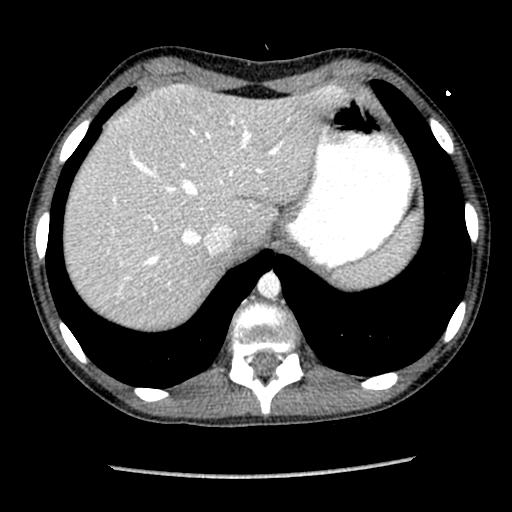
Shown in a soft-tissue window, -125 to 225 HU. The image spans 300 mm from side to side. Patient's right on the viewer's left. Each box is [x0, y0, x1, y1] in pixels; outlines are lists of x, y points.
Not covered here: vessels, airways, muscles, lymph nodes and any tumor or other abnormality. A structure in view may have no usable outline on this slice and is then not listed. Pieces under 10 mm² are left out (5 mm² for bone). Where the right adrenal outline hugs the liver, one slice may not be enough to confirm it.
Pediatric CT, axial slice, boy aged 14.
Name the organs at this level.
Right lung, liver, vertebral canal, left lung, stomach and spleen.
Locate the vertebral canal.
At [249, 350, 280, 375].
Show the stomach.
Outline 331,85 360,92 384,112 414,162 416,182 405,212 385,241 363,257 331,271 323,271 282,238 277,223 307,185 324,111 320,93; area 54.9 cm².
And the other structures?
Right lung: outline 126,89 130,89 131,94 101,124 97,137 71,179 63,205 63,267 71,287 85,306 99,318 125,330 163,334 186,324 231,270 265,250 273,254 273,265 257,278 231,314 223,341 210,363 198,373 167,387 132,385 99,367 86,354 60,315 46,269 52,200 62,170 100,111; area 46.1 cm²
Liver: outline 173,83 261,100 312,91 322,101 322,113 305,184 294,200 279,208 265,236 222,273 184,322 166,330 138,330 104,317 75,290 65,264 63,219 74,180 101,133 142,95; area 151.7 cm²
Left lung: outline 374,80 391,85 413,105 447,155 463,201 463,221 469,238 469,266 461,298 427,350 406,365 362,375 331,367 318,356 284,296 274,263 277,256 285,256 336,292 353,296 395,280 419,254 426,234 422,174 404,134 372,86; area 69.9 cm²
Spleen: outline 416,212 419,212 420,220 419,241 409,262 393,278 373,287 356,290 346,289 335,281 335,272 359,262 383,248 409,215; area 9.8 cm²
Bone: [36, 214, 48, 257]; outline 85,121 87,122 87,128 83,137 70,155 64,160 62,160 60,158 60,154 65,141 69,135 81,123; outline 60,324 63,324 72,334 83,353 85,361 81,361 77,358 69,348 62,335; [135, 388, 167, 401]; outline 237,342 241,345 268,342 285,344 287,346 283,351 276,351 272,347 267,346 262,347 242,357 253,370 252,379 258,380 264,387 272,380 276,380 279,377 275,372 276,368 288,356 295,354 298,358 302,374 299,379 286,384 272,396 267,413 262,411 260,401 251,388 234,381 230,377 232,361 235,354 234,346; outline 257,305 261,308 275,310 274,318 276,320 269,320 265,322 262,321 260,323 253,323 250,325 247,322 245,323 245,325 243,323 239,324 237,320 241,317 242,314 245,313 247,310 248,311 253,307 254,308; [362, 373, 396, 390]; outline 432,120 436,121 449,136 452,143 452,150 450,152 447,151 439,143 434,135 431,125; outline 461,303 464,304 464,314 461,323 453,336 450,339 446,340 445,337 448,324 456,309; [465, 204, 478, 240]
Body surface (skin): outline 157,46 184,46 255,60 292,58 332,48 370,50 397,65 451,122 471,157 487,199 489,260 479,309 465,341 452,359 422,388 392,407 348,419 300,425 196,427 151,423 131,417 98,397 65,366 48,340 30,291 23,248 28,202 50,148 75,112 122,61